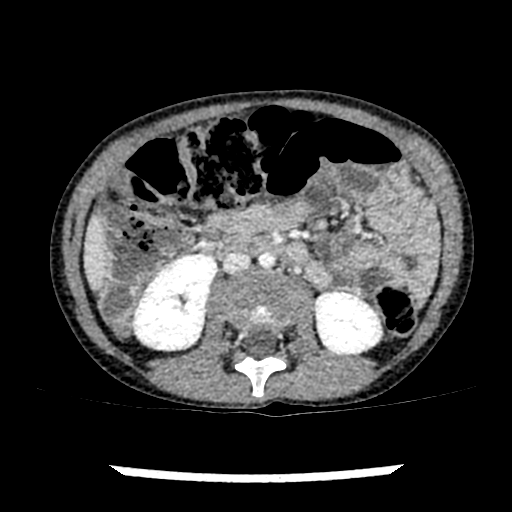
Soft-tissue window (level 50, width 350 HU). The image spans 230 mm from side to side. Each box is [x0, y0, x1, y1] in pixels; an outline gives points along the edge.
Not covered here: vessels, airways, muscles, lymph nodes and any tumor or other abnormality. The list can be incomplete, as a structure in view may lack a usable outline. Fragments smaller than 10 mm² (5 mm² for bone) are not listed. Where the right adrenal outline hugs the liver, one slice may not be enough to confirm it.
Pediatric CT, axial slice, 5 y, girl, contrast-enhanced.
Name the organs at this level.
Spinal canal, liver, gallbladder, duodenum, small intestine, large intestine, right kidney and left kidney.
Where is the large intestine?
Outline 269,104 307,110 313,117 288,139 267,174 261,194 234,208 193,202 176,209 187,247 165,263 147,283 133,308 131,333 127,338 119,339 102,317 97,301 97,294 106,283 109,265 102,222 95,209 100,192 107,184 115,192 125,192 131,187 131,174 122,166 144,142 190,127 203,127 214,118; [372, 282, 418, 337].
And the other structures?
Spinal canal: [245, 330, 276, 359]
Liver: [84, 212, 106, 291]
Gallbladder: [109, 169, 130, 190]
Duodenum: outline 237,235 262,240 269,243 271,245 271,248 267,251 261,252 255,257 246,252 231,251 225,255 221,260 209,255 206,252 205,249 208,243 222,241
Small intestine: outline 323,117 340,118 381,132 404,157 415,178 430,195 439,224 440,249 435,280 422,308 406,288 390,280 381,282 369,299 341,288 318,291 303,278 299,265 283,265 270,253 275,245 292,241 305,244 306,250 313,252 320,233 336,234 350,214 353,217 353,235 358,240 382,244 384,238 369,226 360,203 349,197 329,205 293,229 272,229 270,241 239,233 196,242 195,233 203,229 198,222 202,212 234,210 262,196 266,192 268,176 292,136 313,120
Right kidney: outline 188,254 208,256 217,264 207,291 201,333 196,342 186,349 150,348 137,338 132,325 138,302 149,283 165,265
Left kidney: outline 330,290 353,294 374,310 383,327 383,337 375,346 361,353 342,355 331,351 322,343 316,326 314,302 320,294
Skeleton: outline 247,357 250,357 255,361 260,361 267,357 274,357 280,359 286,365 281,370 273,371 267,377 263,384 263,394 261,396 253,395 254,389 251,380 243,372 237,370 235,367 236,364 240,363; [258, 307, 265, 314]
Outer skin contour: outline 289,90 332,92 370,102 418,124 444,148 465,188 473,227 471,276 459,310 434,347 405,378 384,393 357,403 327,407 275,405 250,411 230,411 168,402 129,387 105,371 83,348 70,328 54,291 50,240 56,210 68,183 104,138 144,114 215,94